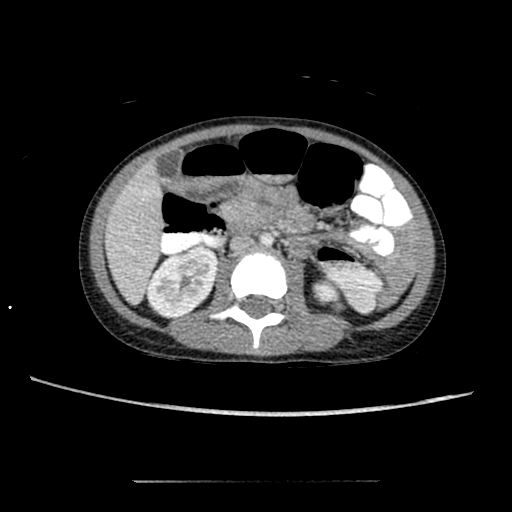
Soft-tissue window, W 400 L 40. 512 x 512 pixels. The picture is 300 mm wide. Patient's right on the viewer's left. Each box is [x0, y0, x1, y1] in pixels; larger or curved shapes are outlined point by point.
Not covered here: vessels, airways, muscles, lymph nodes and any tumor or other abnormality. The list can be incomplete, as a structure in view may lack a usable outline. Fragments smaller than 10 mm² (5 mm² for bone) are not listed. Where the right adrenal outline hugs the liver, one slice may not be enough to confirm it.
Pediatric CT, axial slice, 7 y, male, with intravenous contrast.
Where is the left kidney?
Outline 318,281 323,281 331,285 338,292 339,298 335,301 319,300 313,292 313,287.
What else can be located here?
- Liver: outline 148,160 152,161 160,196 159,241 141,298 131,304 122,294 110,269 105,233 114,202
- Gallbladder: outline 174,148 179,148 181,150 178,174 173,181 165,182 162,181 157,174 155,159 161,153
- Small intestine: outline 369,162 379,166 395,184 413,214 416,229 415,275 402,296 379,311 376,309 377,298 385,285 384,276 351,247 323,239 315,246 309,259 296,259 284,249 283,240 287,233 280,227 271,224 256,234 232,235 218,209 246,178 251,178 270,187 290,183 300,203 323,221 350,224 355,218 350,206
- Large intestine: outline 272,126 298,132 317,142 343,146 362,155 363,173 348,204 339,211 322,213 301,201 294,177 285,183 270,184 249,172 236,189 217,204 217,213 227,231 223,251 198,244 177,253 161,253 163,189 179,178 184,152 208,142 237,140 253,130; outline 322,243 332,244 347,252 381,279 381,290 375,297 374,308 369,313 362,314 354,309 346,301 337,285 315,264 312,257 316,248
- Right kidney: outline 202,246 211,250 217,258 211,290 195,308 187,313 176,317 165,317 159,314 152,308 147,298 147,289 152,276 168,257
- Bones: outline 234,306 244,311 251,318 254,319 262,318 269,313 278,313 281,314 283,317 278,323 274,325 267,325 261,330 258,345 257,347 254,347 253,335 250,328 247,325 228,315 223,318 213,317 214,315 219,314; outline 254,257 270,257 279,262 285,274 286,285 286,290 281,297 273,298 264,294 249,293 238,298 235,295 231,283 233,271 243,258 246,260
- Skin surface: outline 227,116 314,120 343,128 381,148 414,179 441,230 445,279 432,318 409,346 385,359 342,365 196,363 141,353 118,340 100,323 86,299 78,262 80,229 96,190 125,157 145,143 189,124